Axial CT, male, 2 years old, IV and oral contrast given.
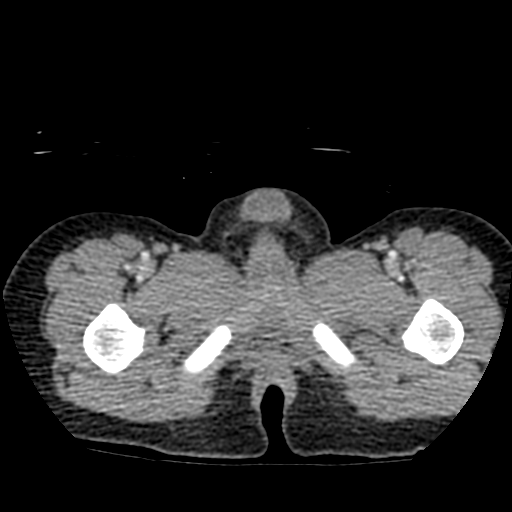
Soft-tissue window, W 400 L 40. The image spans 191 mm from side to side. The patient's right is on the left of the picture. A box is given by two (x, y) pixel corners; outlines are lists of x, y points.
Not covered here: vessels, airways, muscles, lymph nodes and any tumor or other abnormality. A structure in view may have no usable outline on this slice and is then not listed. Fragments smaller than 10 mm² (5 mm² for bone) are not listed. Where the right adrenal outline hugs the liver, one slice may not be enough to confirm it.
Outlined structures:
[{"structure": "right proximal femur", "location": ["outline (108, 303) (120, 306) (129, 318) (145, 331) (142, 351) (124, 369) (118, 372) (106, 371) (95, 364) (85, 353) (82, 343) (86, 327)"], "area": "about 4.2 cm² on this slice"},
{"structure": "left proximal femur", "location": ["outline (427, 298) (433, 298) (447, 307) (460, 321) (464, 331) (463, 342) (458, 351) (450, 360) (441, 365) (436, 365) (423, 356) (406, 350) (402, 344) (402, 333)"], "area": "about 4.0 cm² on this slice"},
{"structure": "other bones", "location": ["outline (222, 325) (226, 326) (230, 331) (231, 337) (228, 342) (220, 350) (220, 352) (213, 360) (204, 368) (197, 372) (191, 372) (187, 370) (185, 368) (185, 361) (217, 327)", "outline (319, 323) (322, 323) (327, 326) (345, 346) (353, 356) (354, 360) (352, 362) (344, 366) (334, 360) (322, 348) (313, 334) (313, 329)"]},
{"structure": "outer skin contour", "location": ["outline (258, 188) (280, 188) (303, 197) (342, 233) (357, 231) (401, 209) (442, 207) (473, 214) (510, 236) (511, 271) (506, 303) (510, 302) (510, 307) (489, 359) (473, 390) (452, 419) (412, 455) (394, 461) (309, 457) (275, 443) (253, 457) (225, 460) (172, 456) (100, 443) (70, 430) (34, 383) (1, 306) (1, 301) (4, 301) (1, 282) (37, 236) (65, 218) (89, 212) (133, 214) (189, 229) (200, 224) (224, 200)"]}]